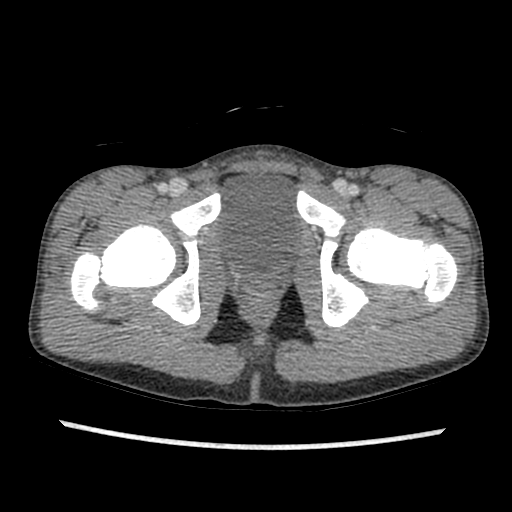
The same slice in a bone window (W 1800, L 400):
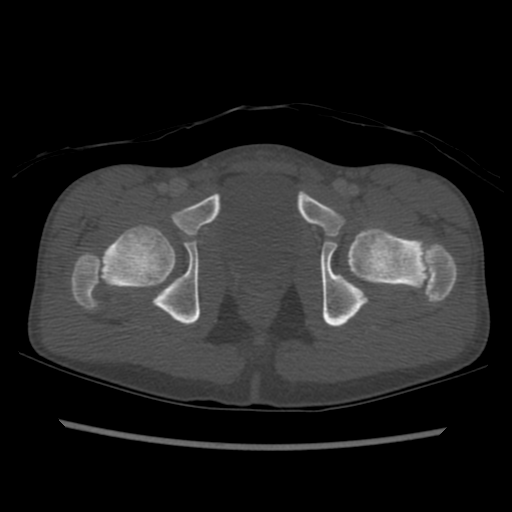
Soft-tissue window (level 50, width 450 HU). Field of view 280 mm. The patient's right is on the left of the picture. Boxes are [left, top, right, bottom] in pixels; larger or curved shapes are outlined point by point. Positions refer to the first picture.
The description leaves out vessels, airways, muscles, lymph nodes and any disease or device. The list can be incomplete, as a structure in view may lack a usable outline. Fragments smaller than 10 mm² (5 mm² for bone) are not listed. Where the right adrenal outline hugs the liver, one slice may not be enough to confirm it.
Transverse CT slice, 7 y, boy, contrast-enhanced.
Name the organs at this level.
Bladder, rectum, upper right femur and upper left femur.
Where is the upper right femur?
Outline 140,225 155,228 170,244 174,262 167,276 162,281 145,287 113,286 100,281 92,293 95,307 89,309 81,305 74,297 71,283 72,271 78,259 86,253 102,256 125,231; area 14.7 cm².
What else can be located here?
Bladder: outline 256,174 279,176 289,181 300,226 295,263 284,276 268,283 248,283 236,277 228,267 221,240 226,183 238,176; area 22.5 cm²
Rectum: [245, 288, 275, 329]; area 2.8 cm²
Upper left femur: outline 371,229 442,247 455,266 455,279 447,294 440,300 430,301 419,287 371,282 358,277 349,265 350,246 361,232; area 15.2 cm²
Remaining bones: outline 192,240 197,241 200,316 194,323 185,325 176,321 162,309 155,306 152,303 152,299 157,293 187,270 189,256 183,243; outline 214,193 219,194 220,202 220,209 216,218 211,222 202,225 195,235 186,235 172,221 171,215 174,212 177,212 183,208 195,204; outline 301,190 319,202 330,207 344,219 344,223 339,229 339,233 337,235 333,237 327,236 325,234 324,229 321,226 309,223 301,216 297,208 297,196; outline 327,239 337,244 331,258 332,271 335,274 340,274 360,288 368,299 368,302 352,318 343,325 335,327 329,326 322,317 323,297 319,261 322,252 321,248
Body surface (skin): outline 257,144 293,148 343,166 410,166 432,172 450,182 469,204 481,236 489,323 487,338 479,354 452,373 383,395 338,405 274,407 167,399 64,367 35,349 29,335 29,312 42,232 55,202 72,183 110,166 185,166 231,148